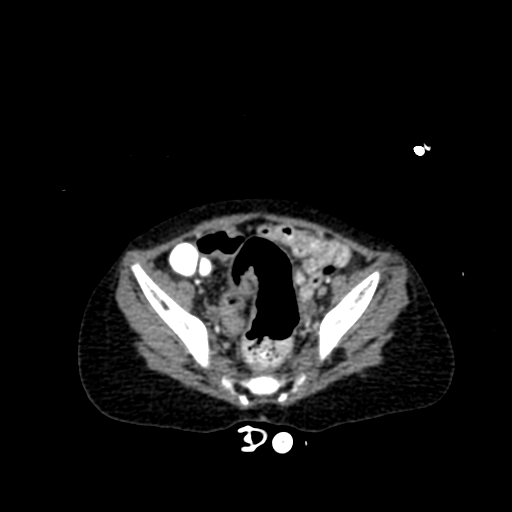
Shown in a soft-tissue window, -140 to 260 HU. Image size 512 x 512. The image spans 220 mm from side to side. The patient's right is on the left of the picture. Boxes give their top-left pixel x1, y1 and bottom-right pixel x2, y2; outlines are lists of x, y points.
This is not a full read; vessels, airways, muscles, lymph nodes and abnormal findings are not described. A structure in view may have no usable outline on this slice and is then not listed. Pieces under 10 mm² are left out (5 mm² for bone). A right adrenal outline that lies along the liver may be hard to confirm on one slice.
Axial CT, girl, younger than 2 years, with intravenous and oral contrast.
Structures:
- Small intestine: outline [265, 222, 287, 223, 298, 228, 329, 234, 345, 244, 353, 256, 343, 269, 327, 276, 318, 285, 312, 296, 302, 301, 299, 296, 293, 254, 274, 237, 254, 230]
- Large intestine: outline [228, 226, 237, 227, 246, 236, 258, 234, 271, 238, 291, 257, 302, 317, 295, 339, 281, 345, 258, 347, 245, 344, 240, 333, 225, 335, 220, 321, 220, 297, 229, 285, 229, 266, 214, 259, 213, 269, 205, 277, 184, 276, 169, 266, 168, 254, 179, 242, 192, 241, 202, 232]
- Rectum: x1=241 y1=342 x2=293 y2=373
- Bones: outline [135, 264, 138, 264, 149, 278, 181, 308, 196, 317, 204, 325, 208, 345, 207, 365, 203, 366, 196, 360, 179, 336, 153, 308, 132, 269, 132, 266]; x1=243 y1=376 x2=279 y2=393; outline [374, 272, 378, 273, 378, 280, 369, 303, 361, 315, 322, 358, 319, 351, 319, 331, 320, 324, 326, 314, 353, 288]
- Skin surface: outline [260, 197, 290, 199, 315, 206, 389, 242, 408, 259, 425, 284, 453, 349, 453, 374, 447, 389, 436, 401, 418, 409, 314, 432, 291, 432, 256, 425, 208, 432, 185, 431, 123, 422, 106, 415, 94, 405, 83, 387, 78, 368, 80, 325, 92, 292, 123, 249, 146, 229, 189, 208, 220, 200]